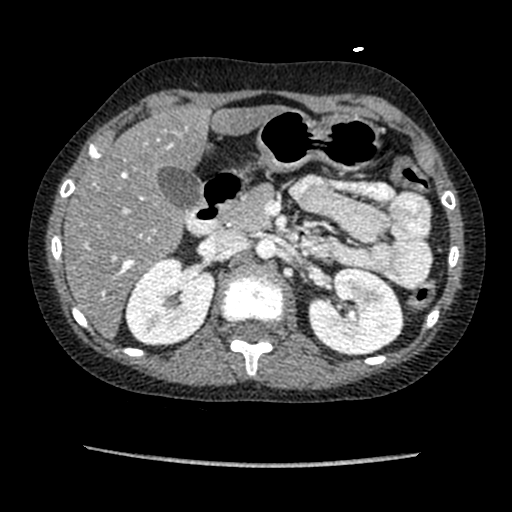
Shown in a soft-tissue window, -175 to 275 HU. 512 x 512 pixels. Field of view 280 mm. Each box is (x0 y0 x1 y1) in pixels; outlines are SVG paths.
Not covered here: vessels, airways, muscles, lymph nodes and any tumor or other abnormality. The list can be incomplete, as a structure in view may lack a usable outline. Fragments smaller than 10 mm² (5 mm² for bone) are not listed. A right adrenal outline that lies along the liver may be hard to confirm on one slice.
Axial CT, 10 y, boy, IV contrast given.
Structures:
Spinal canal: (236 322 265 341)
Liver: outline M179 106L214 109L284 107L243 133L225 134L209 129L201 157L191 169L170 162H162L154 169L152 177L156 190L181 218V235L171 251L147 266L136 278L126 297L117 331L111 339H106L70 291L64 264L66 214L85 171L119 137L147 118Z
Gallbladder: (155 164 202 212)
Stomach: outline M292 109L303 112L317 123L337 118H360L372 122L380 135L375 158L358 170L340 169L319 159L308 161L290 171L272 169L258 151V132L268 118Z
Pancreas: (221 182 273 232)
Duodenum: outline M227 169L246 171L249 173L248 179L241 192L223 206L215 227L207 233L195 236L186 227V217L201 206L204 197L203 183L216 173Z; (287 226 311 247)
Small intestine: outline M305 175L382 181L397 192L412 191L424 196L431 212L427 237L431 263L425 278L415 287H405L369 269L342 265L313 254L314 243L321 236H329L352 248L366 249L369 246L349 236L332 219L306 211L292 198L289 187Z
Large intestine: (389 154 430 193); (407 280 436 310)
Right kidney: outline M165 259L176 260L190 270L209 272L214 280L213 292L203 321L194 332L173 343L147 344L138 340L130 331L126 321V306L143 274Z
Left kidney: outline M347 268L365 270L379 277L391 288L401 308L402 326L398 335L369 353L349 354L334 349L317 337L310 324V302L319 297L334 300L337 296L334 277Z
Bones: (51 236 61 259); (60 180 74 197); (72 308 86 326); (89 144 100 158); (124 348 142 356); (223 272 282 320); outline M235 339L244 341L252 345H255L261 341H266L272 346V348L269 351L263 352L257 359V367L254 375H250L248 373L246 369V359L244 355L240 351L232 350L230 347L231 343Z; (365 356 385 364); (427 310 438 326); (441 191 455 209); (449 246 458 266)
Skin surface: outline M190 56L253 62H357L393 76L424 106L471 179L481 205L485 234L483 277L473 315L455 346L425 375L402 389L364 400L324 403L190 401L143 395L115 387L83 369L58 343L40 311L28 265L30 219L42 178L69 139L128 78L154 63Z